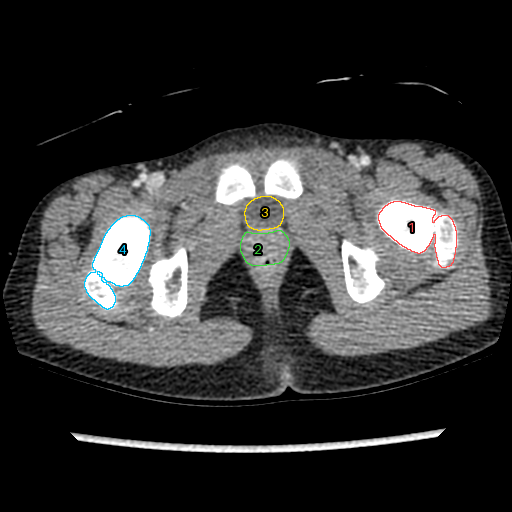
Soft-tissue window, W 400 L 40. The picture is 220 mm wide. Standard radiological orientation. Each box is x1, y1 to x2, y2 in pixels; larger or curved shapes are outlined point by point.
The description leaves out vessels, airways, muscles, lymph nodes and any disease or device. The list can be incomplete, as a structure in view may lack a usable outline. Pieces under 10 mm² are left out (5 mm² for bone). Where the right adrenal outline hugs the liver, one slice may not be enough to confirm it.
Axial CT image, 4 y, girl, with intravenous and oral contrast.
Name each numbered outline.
1: upper left femur
2: rectum
3: bladder
4: upper right femur
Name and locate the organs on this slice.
Upper right femur at outline [126, 215, 138, 216, 149, 225, 149, 242, 141, 266, 128, 285, 119, 286, 109, 281, 106, 282, 115, 295, 113, 306, 106, 309, 88, 295, 84, 281, 90, 272, 95, 271, 92, 262, 105, 233, 117, 219]. The rectum is at x1=240 y1=230 x2=289 y2=265. Bladder at x1=244 y1=196 x2=283 y2=230. Upper left femur at outline [393, 201, 435, 210, 433, 222, 441, 215, 448, 215, 452, 219, 456, 230, 456, 247, 451, 265, 441, 267, 438, 264, 434, 247, 434, 234, 426, 249, 417, 253, 399, 244, 381, 228, 378, 214, 385, 205]. Remaining bones: x1=149 y1=248 x2=187 y2=317; x1=216 y1=165 x2=255 y2=204; x1=264 y1=160 x2=302 y2=198; x1=341 y1=240 x2=384 y2=303. Body surface (skin) at outline [263, 123, 289, 124, 341, 137, 431, 140, 456, 148, 474, 159, 488, 174, 510, 219, 511, 271, 507, 299, 510, 303, 492, 342, 465, 359, 380, 387, 229, 402, 178, 399, 126, 389, 48, 365, 28, 356, 19, 347, 1, 301, 1, 287, 30, 215, 52, 189, 91, 170, 168, 155, 219, 132].